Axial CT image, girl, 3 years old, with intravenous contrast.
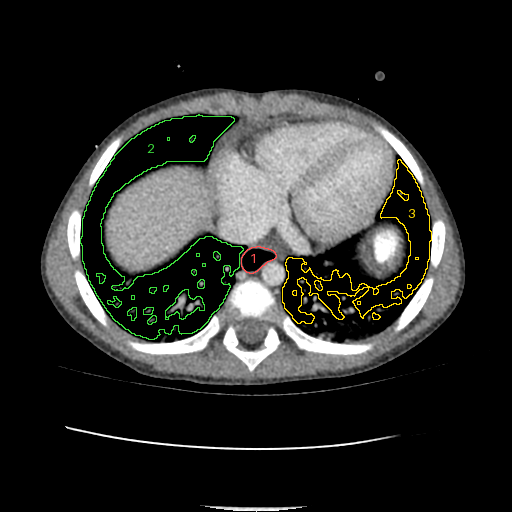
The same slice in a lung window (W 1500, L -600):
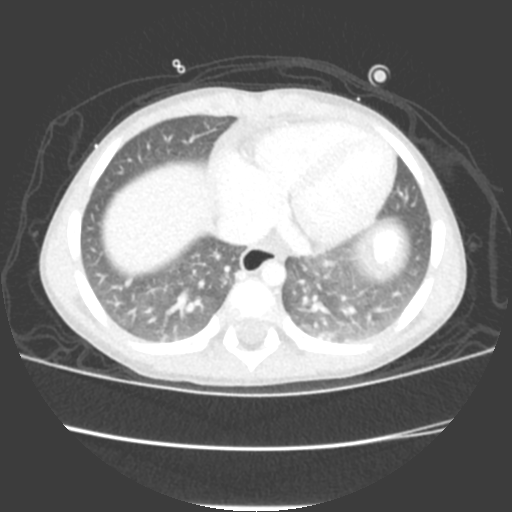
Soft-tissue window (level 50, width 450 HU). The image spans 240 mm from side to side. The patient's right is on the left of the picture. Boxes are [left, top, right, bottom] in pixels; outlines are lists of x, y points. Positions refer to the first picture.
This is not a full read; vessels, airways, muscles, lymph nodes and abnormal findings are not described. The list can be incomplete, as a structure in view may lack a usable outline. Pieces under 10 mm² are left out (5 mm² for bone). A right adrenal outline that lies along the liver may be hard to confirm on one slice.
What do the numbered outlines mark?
1: esophagus
2: right lung
3: left lung
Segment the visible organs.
The right lung is at outline 198,114 234,118 213,142 207,158 204,161 167,161 152,167 116,191 105,208 100,224 103,252 113,268 124,276 122,284 111,287 115,290 127,288 137,276 165,268 205,236 241,246 243,250 239,254 239,267 231,276 230,267 223,267 221,281 229,283 230,287 219,308 200,329 181,334 175,325 170,334 160,329 156,338 148,339 131,333 115,321 96,295 82,261 82,218 99,178 114,155 131,138 164,120 with a hole 185,289 190,298 199,296 202,299 204,309 197,307 182,319 177,311 167,317 165,311. Liver: outline 176,166 197,168 208,175 213,204 211,219 162,261 145,269 130,270 115,259 108,247 106,224 110,209 119,194 130,186 158,170. The heart is at outline 294,118 325,118 354,124 381,138 394,155 391,181 373,218 334,244 306,253 285,251 242,237 222,219 211,191 212,165 227,143 260,124. The spinal canal is at [239, 318, 264, 342]. The esophagus is at [241, 246, 276, 273]. Left lung: outline 398,159 415,179 429,215 429,259 421,282 406,298 398,289 392,291 391,297 399,297 401,303 387,307 376,305 363,318 352,301 361,296 367,287 354,296 328,291 329,295 335,294 339,298 338,309 344,317 338,319 316,293 309,295 310,286 302,277 297,280 303,293 298,309 311,313 314,318 311,323 297,323 282,302 282,287 288,277 285,265 288,257 302,258 306,264 303,263 301,268 305,272 309,267 315,276 324,280 329,280 335,269 340,277 347,273 353,290 361,283 373,288 385,284 399,276 406,267 410,242 404,226 395,217 380,217 394,185; [372, 312, 380, 319]. Large intestine at [372, 225, 401, 270]. The bones are at [67, 211, 80, 257]; outline 77,271 85,278 99,303 105,316 105,324 103,324 95,317 83,300 75,279 75,274; outline 118,139 119,143 115,151 98,177 93,183 90,184 91,173 102,154 114,141; outline 215,316 218,319 219,325 217,331 208,339 203,348 195,351 177,354 151,354 134,348 130,343 132,342 139,344 159,344 184,340 196,335 203,330; outline 230,327 233,329 237,339 236,347 241,351 256,352 262,350 265,347 264,342 268,334 268,331 271,328 276,333 279,343 271,353 260,361 252,370 250,370 248,366 231,352 223,342 226,332; [231, 281, 273, 316]; outline 287,317 296,328 310,337 321,339 323,341 328,341 331,343 348,345 369,345 370,347 365,351 355,354 331,354 309,351 301,348 284,329 283,321; outline 380,129 385,130 391,134 410,153 421,173 421,182 401,156 384,137; outline 430,278 432,279 432,285 424,304 416,315 407,324 402,328 397,329 404,310 426,280; [431, 221, 445, 266]. The skin surface is at outline 204,89 315,91 359,104 390,123 430,171 457,228 463,251 464,281 459,299 446,319 412,348 369,371 342,378 257,387 199,385 149,377 114,359 76,331 52,302 41,271 46,236 62,200 91,155 123,123 160,102.